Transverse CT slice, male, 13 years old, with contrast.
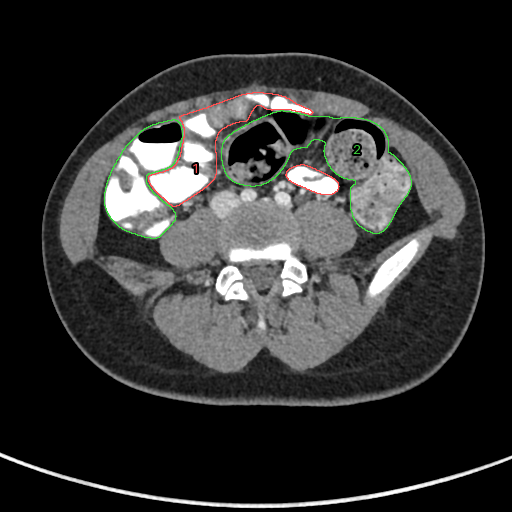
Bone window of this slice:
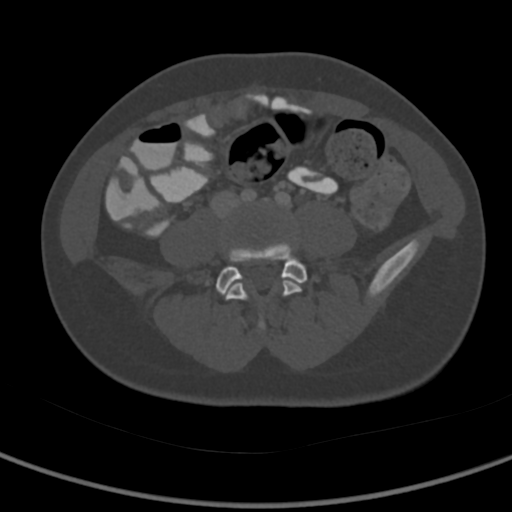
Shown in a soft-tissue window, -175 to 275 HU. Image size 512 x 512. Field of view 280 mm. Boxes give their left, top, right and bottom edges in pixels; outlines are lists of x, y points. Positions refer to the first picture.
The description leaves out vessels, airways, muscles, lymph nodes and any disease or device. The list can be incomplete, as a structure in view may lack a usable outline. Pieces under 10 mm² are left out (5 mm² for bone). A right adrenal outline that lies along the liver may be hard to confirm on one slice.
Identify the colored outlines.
1: small intestine
2: large intestine
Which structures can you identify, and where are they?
The large intestine is at outline (172, 119) (177, 120) (182, 129) (177, 157) (171, 166) (149, 173) (146, 182) (173, 209) (176, 216) (159, 237) (144, 237) (122, 229) (110, 218) (104, 205) (105, 187) (125, 146) (144, 128); outline (280, 110) (309, 116) (363, 118) (384, 130) (388, 151) (408, 171) (411, 186) (383, 231) (372, 233) (356, 223) (350, 209) (350, 187) (355, 181) (339, 176) (330, 168) (324, 156) (325, 143) (321, 140) (314, 139) (307, 147) (294, 149) (280, 172) (261, 185) (239, 184) (226, 175) (221, 160) (224, 139) (245, 124). Small intestine: outline (252, 92) (285, 96) (313, 112) (271, 110) (257, 105) (246, 121) (228, 125) (218, 133) (215, 141) (214, 179) (179, 205) (169, 204) (152, 188) (148, 176) (167, 170) (176, 163) (184, 136) (179, 116); outline (300, 164) (304, 164) (315, 168) (334, 178) (338, 182) (339, 186) (337, 191) (332, 194) (320, 194) (306, 189) (288, 180) (285, 175) (286, 171) (289, 168). Bones: outline (228, 266) (235, 267) (241, 274) (242, 277) (240, 281) (247, 295) (245, 299) (226, 299) (225, 296) (216, 289) (216, 281) (221, 271); outline (281, 243) (287, 244) (290, 248) (291, 256) (305, 267) (307, 278) (298, 285) (301, 288) (301, 291) (299, 292) (294, 292) (288, 295) (282, 294) (284, 287) (282, 284) (281, 274) (286, 261) (284, 259) (250, 258) (248, 260) (242, 261) (232, 261) (230, 259) (230, 252) (233, 249) (248, 248) (252, 250) (262, 250) (270, 245); outline (412, 240) (415, 240) (418, 244) (417, 250) (413, 257) (386, 287) (378, 293) (371, 295) (369, 292) (369, 288) (379, 268) (386, 260). Skin surface at outline (262, 52) (319, 54) (372, 74) (406, 98) (451, 143) (471, 173) (485, 230) (485, 266) (477, 305) (459, 346) (445, 365) (430, 379) (406, 393) (339, 407) (204, 405) (167, 399) (133, 389) (94, 365) (74, 343) (54, 308) (42, 261) (42, 219) (52, 185) (84, 135) (123, 96) (171, 66) (214, 54) (253, 55).